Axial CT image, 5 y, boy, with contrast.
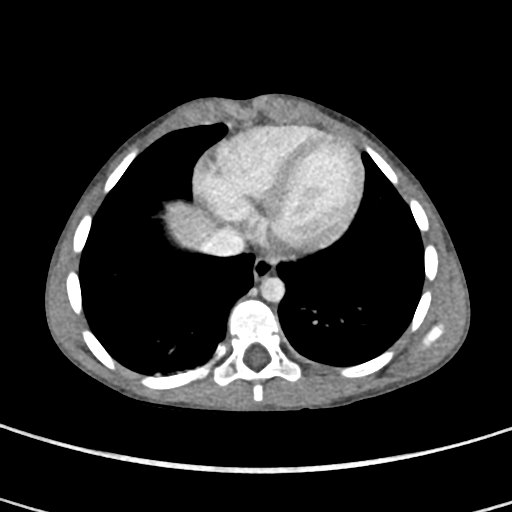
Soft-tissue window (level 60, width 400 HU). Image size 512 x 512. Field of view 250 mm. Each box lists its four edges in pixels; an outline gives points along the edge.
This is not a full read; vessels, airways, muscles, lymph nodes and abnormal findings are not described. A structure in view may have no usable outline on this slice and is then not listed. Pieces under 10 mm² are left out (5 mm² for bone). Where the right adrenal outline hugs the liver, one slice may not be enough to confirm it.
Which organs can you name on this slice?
Vertebral canal, right lung, left lung, heart, esophagus and liver.
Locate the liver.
Outline (174, 199) (187, 200) (193, 203) (208, 214) (218, 225) (217, 229) (203, 244) (193, 251) (183, 250) (172, 245) (163, 229) (160, 218) (160, 207) (162, 203); area 5.2 cm².
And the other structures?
- Vertebral canal: outline (252, 343) (261, 344) (269, 353) (270, 360) (267, 364) (262, 367) (251, 367) (247, 365) (243, 360) (243, 356) (246, 349)
- Right lung: outline (215, 124) (222, 124) (226, 131) (195, 160) (188, 185) (175, 187) (170, 194) (159, 198) (149, 211) (143, 229) (145, 253) (149, 262) (161, 272) (170, 259) (194, 255) (232, 258) (248, 254) (253, 258) (253, 282) (229, 308) (223, 336) (202, 361) (182, 369) (142, 373) (115, 358) (92, 330) (82, 302) (82, 253) (94, 217) (106, 197) (147, 148) (171, 132) with a hole (175, 342) (178, 345) (172, 356) (164, 356); area 55.3 cm²
- Left lung: outline (365, 154) (389, 181) (413, 217) (423, 248) (423, 282) (410, 321) (388, 347) (360, 363) (333, 365) (303, 355) (286, 336) (278, 315) (286, 294) (286, 283) (278, 273) (278, 266) (313, 256) (347, 233) (364, 198) (366, 168) (362, 157); area 42.7 cm²
- Heart: outline (260, 125) (308, 126) (341, 136) (354, 146) (363, 168) (359, 201) (345, 229) (326, 246) (305, 253) (277, 255) (255, 243) (233, 224) (213, 216) (194, 197) (193, 172) (200, 157) (226, 137); area 40.7 cm²
- Esophagus: left=254, top=258, right=273, bottom=279
- Bone: outline (72, 272) (77, 276) (80, 289) (80, 310) (77, 313) (71, 306) (66, 286) (67, 278); left=73, top=216, right=90, bottom=251; outline (85, 331) (89, 332) (98, 341) (113, 362) (113, 368) (108, 367) (100, 361) (88, 347) (83, 336) (83, 333); outline (132, 152) (135, 153) (133, 158) (113, 186) (106, 190) (105, 185) (110, 175); outline (206, 366) (208, 371) (205, 375) (202, 377) (192, 379) (187, 383) (173, 388) (150, 388) (142, 382) (144, 379) (148, 377) (166, 377) (196, 370); outline (248, 300) (261, 302) (272, 313) (278, 330) (271, 334) (279, 337) (279, 349) (290, 362) (299, 368) (300, 375) (296, 380) (291, 381) (279, 375) (267, 378) (236, 378) (225, 385) (220, 385) (214, 380) (215, 369) (232, 354) (234, 350) (232, 340) (238, 338) (230, 331) (234, 309) (240, 303) with a hole (254, 341) (264, 345) (272, 358) (258, 373) (249, 369) (242, 362) (244, 350); left=217, top=346, right=225, bottom=356; left=253, top=385, right=262, bottom=400; outline (387, 352) (392, 353) (390, 359) (380, 368) (371, 373) (357, 377) (348, 377) (342, 373) (345, 369) (368, 362); outline (367, 148) (370, 148) (378, 154) (391, 168) (396, 175) (396, 182) (393, 182) (382, 171) (368, 152); left=410, top=200, right=428, bottom=230; left=412, top=292, right=430, bottom=330; left=424, top=326, right=441, bottom=344; left=425, top=246, right=438, bottom=279
- Body surface (skin): outline (262, 94) (299, 96) (354, 120) (380, 140) (417, 179) (443, 221) (465, 278) (469, 325) (463, 342) (446, 363) (426, 377) (388, 393) (337, 407) (231, 411) (181, 407) (125, 395) (77, 367) (52, 336) (44, 296) (48, 269) (58, 239) (92, 179) (137, 132) (192, 100) (212, 97) (245, 99)